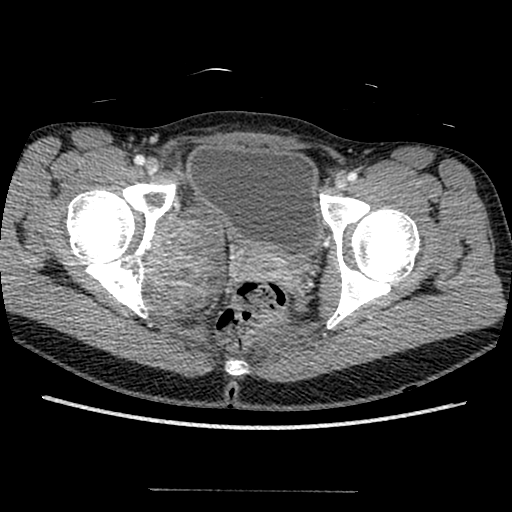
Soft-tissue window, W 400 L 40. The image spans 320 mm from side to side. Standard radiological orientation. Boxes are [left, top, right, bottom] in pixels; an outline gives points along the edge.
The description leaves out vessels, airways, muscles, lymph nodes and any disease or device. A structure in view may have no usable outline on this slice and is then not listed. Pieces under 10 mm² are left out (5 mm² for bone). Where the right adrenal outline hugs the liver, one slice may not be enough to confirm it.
CT, axial slice, 16-year-old female, with intravenous and oral contrast.
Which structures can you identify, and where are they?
Right proximal femur at outline 95,190 110,192 120,198 129,208 132,217 132,233 126,247 119,256 103,262 89,262 80,258 70,245 66,227 66,215 71,202 79,195. Urinary bladder at outline 203,145 276,150 307,157 317,171 316,196 322,226 317,246 309,251 294,252 276,245 254,244 240,239 227,220 198,197 189,182 186,172 188,158 194,149. The rectum is at outline 256,278 272,280 282,288 288,302 287,314 279,325 248,350 241,353 227,353 216,343 216,322 235,289 242,282. Uterus and cervix at outline 258,247 274,248 296,257 300,263 300,275 297,282 291,286 287,286 265,276 242,276 238,270 241,258 248,251. The left proximal femur is at outline 387,209 396,210 407,216 415,225 420,242 411,270 406,276 394,281 383,281 365,274 358,265 353,240 363,219. The other bones are at outline 136,184 172,184 175,187 171,204 156,220 149,246 145,251 147,268 141,281 140,292 147,301 147,306 142,314 115,298 87,271 86,264 113,260 127,247 133,233 133,217 130,208 120,196 124,189; outline 236,359 242,359 248,364 249,370 245,374 235,375 228,370 228,362 230,360; outline 323,194 359,200 364,202 372,212 361,220 352,238 355,258 360,270 368,277 383,282 393,283 405,277 407,279 399,285 394,284 385,294 362,304 333,326 330,326 328,322 338,307 342,276 334,235 320,206 320,197. Skin surface: outline 221,110 290,116 338,136 362,142 433,144 450,148 471,159 490,179 510,223 510,298 493,345 468,363 396,395 348,407 299,412 184,407 140,399 80,377 23,346 12,331 1,298 0,229 1,213 16,166 32,134 44,126 62,122 103,122 148,128.